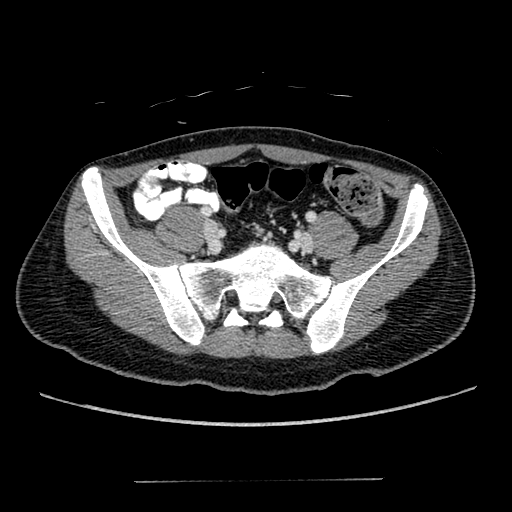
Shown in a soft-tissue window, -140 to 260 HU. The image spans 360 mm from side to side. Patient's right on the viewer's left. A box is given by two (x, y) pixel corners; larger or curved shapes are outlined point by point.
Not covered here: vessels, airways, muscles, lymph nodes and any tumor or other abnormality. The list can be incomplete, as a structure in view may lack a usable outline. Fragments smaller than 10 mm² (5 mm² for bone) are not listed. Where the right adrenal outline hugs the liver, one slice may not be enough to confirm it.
Axial CT image, 15 y, male, with intravenous and oral contrast.
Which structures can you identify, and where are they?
Small intestine at outline (176, 159) (187, 160) (203, 166) (207, 170) (207, 174) (203, 180) (195, 183) (175, 181) (168, 178) (163, 182) (161, 190) (164, 192) (177, 187) (185, 190) (196, 187) (211, 191) (217, 196) (218, 209) (216, 211) (211, 206) (202, 203) (173, 202) (163, 210) (156, 220) (149, 222) (139, 213) (133, 200) (137, 179) (152, 166); about 15.3 cm² on this slice. Large intestine at outline (252, 160) (261, 160) (282, 169) (307, 168) (320, 163) (356, 168) (380, 184) (384, 195) (383, 216) (374, 226) (363, 225) (347, 216) (318, 183) (307, 185) (290, 203) (271, 190) (253, 192) (240, 212) (230, 215) (222, 208) (209, 168); about 31.5 cm² on this slice. The skeleton is at outline (89, 168) (97, 169) (105, 201) (123, 243) (143, 262) (157, 267) (216, 262) (250, 248) (270, 246) (311, 274) (329, 278) (335, 286) (369, 270) (392, 248) (415, 185) (422, 187) (427, 205) (416, 236) (383, 262) (357, 291) (345, 318) (343, 333) (329, 349) (315, 352) (307, 332) (310, 319) (323, 304) (323, 299) (302, 317) (297, 317) (276, 291) (263, 309) (247, 311) (241, 307) (234, 289) (223, 292) (219, 307) (225, 314) (236, 310) (246, 323) (230, 327) (222, 321) (211, 322) (203, 317) (199, 306) (193, 302) (203, 326) (199, 342) (193, 344) (172, 329) (147, 276) (107, 239) (96, 223) (82, 187) (82, 177); outline (274, 311) (277, 312) (280, 316) (282, 322) (280, 325) (273, 327) (260, 322). The outer skin contour is at outline (230, 126) (279, 126) (304, 130) (391, 154) (422, 170) (445, 198) (471, 255) (475, 298) (462, 332) (435, 353) (390, 373) (353, 375) (319, 391) (285, 395) (253, 395) (205, 385) (148, 383) (88, 365) (35, 338) (18, 314) (16, 281) (26, 254) (73, 176) (85, 165) (106, 156) (180, 134).